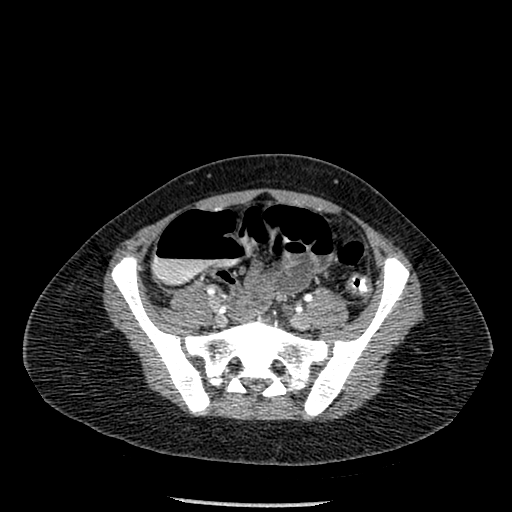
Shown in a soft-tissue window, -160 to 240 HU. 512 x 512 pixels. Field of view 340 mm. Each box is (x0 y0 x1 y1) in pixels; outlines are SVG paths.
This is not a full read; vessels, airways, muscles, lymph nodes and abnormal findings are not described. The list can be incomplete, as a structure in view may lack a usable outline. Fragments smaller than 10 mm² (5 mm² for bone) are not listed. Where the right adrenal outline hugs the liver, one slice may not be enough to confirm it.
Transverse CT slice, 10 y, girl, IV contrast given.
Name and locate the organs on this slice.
The large intestine is at outline M192 207L235 209L238 214L235 236L244 246L245 256L235 265L202 271L181 285H170L154 274L151 266L152 251L164 227L178 214Z; outline M349 239L359 240L365 246V255L362 261L359 264L352 267H346L342 265L337 261L335 257L338 245L341 242Z; outline M352 273L362 274L369 279L371 291L368 295L358 296L352 294L349 291L347 286V279L348 276Z. Small intestine: outline M262 203L290 204L326 217L334 231L333 256L329 265L305 288L276 297L259 317L234 321L226 311L229 286L212 274L226 269L241 284L244 282L251 261L238 235L240 222L246 208Z. Skeleton: outline M125 258L135 260L137 289L149 320L160 331L179 339L181 350L186 359L199 374L201 385L209 400L208 405L201 411H192L185 402L153 342L140 326L112 277L113 269Z; outline M257 322L302 339L322 340L326 344L327 355L310 363L308 376L302 381L303 387L290 385L292 375L284 363L275 358L268 369L280 379L286 391L274 396L264 395L263 391L273 383V379L242 375L244 366L237 356L226 363L218 376L221 381L213 384L206 373L204 358L191 354L186 347L187 336H207Z; (227 378 245 392); outline M388 258L396 259L408 272L399 298L369 339L339 392L319 413L310 415L305 410V403L319 374L333 356L334 343L357 339L375 316L381 300L384 266Z. The outer skin contour is at outline M251 154L308 156L353 173L411 221L462 279L487 325L491 353L467 399L439 430L392 451L334 463H228L165 455L136 447L64 415L42 396L24 362L22 344L32 308L59 269L104 224L166 182L204 164Z.